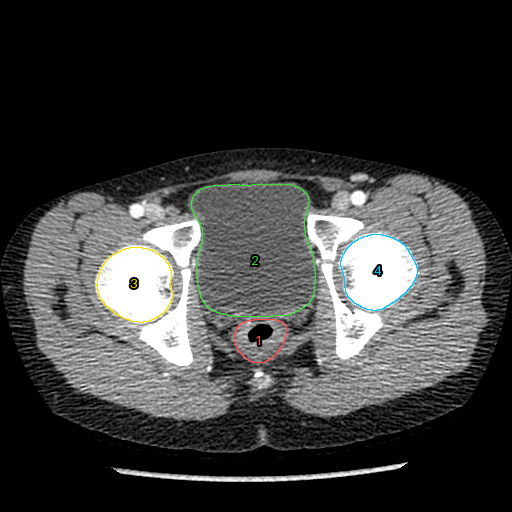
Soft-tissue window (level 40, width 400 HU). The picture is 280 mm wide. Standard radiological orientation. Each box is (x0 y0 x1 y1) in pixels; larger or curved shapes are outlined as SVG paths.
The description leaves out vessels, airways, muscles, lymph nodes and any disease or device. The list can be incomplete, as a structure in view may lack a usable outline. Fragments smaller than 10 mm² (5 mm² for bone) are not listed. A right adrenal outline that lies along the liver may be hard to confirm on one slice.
Axial CT, 12-year-old boy, IV and oral contrast given.
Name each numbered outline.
1: rectum
2: bladder
3: head of the right femur
4: head of the left femur
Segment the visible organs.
- Bladder: outline M228 184H291L307 194L309 202L304 229L313 255L315 283L309 303L294 313L233 316L216 312L202 301L196 278L202 229L190 204L199 189Z
- Rectum: (234 319 286 363)
- Head of the right femur: outline M129 247L155 251L165 259L171 270V301L163 313L149 321H131L117 315L104 304L98 294L96 284L102 265L112 254Z
- Head of the left femur: outline M370 234H382L400 241L408 249L417 267L415 280L407 291L397 300L377 310L361 307L347 296L340 266L346 248L358 238Z
- Remaining bones: outline M191 220L197 221L200 238L191 250L186 266L190 271L186 326L192 354V360L186 366L168 361L139 336L142 330L177 307L183 286L181 271L185 268L178 265L169 251L161 249L144 237V234L157 227Z; (307 214 363 260); outline M323 263H330L332 265V279L336 293L340 301L351 313L353 314L354 310L357 309L372 318L380 320L382 324L356 354L345 359L341 358L336 353L335 310L326 279L321 269Z
- Body surface (skin): outline M239 148H298L394 164L458 184L485 203L510 241V299L489 359L463 403L417 427L359 443L325 449H260L246 453H204L139 445L80 427L51 408L22 359L1 298V251L17 227L39 206L78 188L187 156Z